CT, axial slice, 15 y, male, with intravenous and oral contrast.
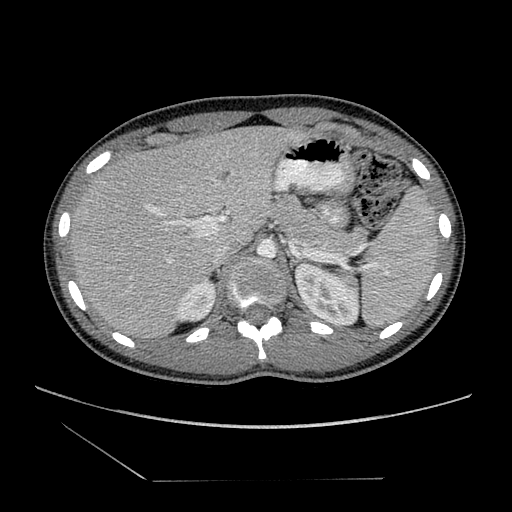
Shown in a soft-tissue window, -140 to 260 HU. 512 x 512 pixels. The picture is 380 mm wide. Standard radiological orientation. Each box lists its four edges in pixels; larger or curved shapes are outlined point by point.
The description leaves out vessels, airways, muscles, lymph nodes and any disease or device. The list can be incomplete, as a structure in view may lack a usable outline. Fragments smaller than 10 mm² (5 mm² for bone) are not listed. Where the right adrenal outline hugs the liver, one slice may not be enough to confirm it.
Outlined structures:
Liver: outline (254, 126) (275, 126) (313, 134) (287, 146) (278, 155) (273, 166) (269, 208) (263, 224) (243, 247) (179, 297) (174, 325) (168, 334) (141, 339) (112, 327) (83, 294) (72, 264) (71, 224) (78, 200) (87, 185) (104, 167) (120, 157)
Right kidney: outline (202, 281) (209, 282) (215, 289) (215, 298) (210, 311) (200, 319) (194, 321) (180, 321) (177, 318) (177, 307) (179, 300) (190, 288)
Spinal canal: outline (256, 302) (263, 304) (268, 309) (268, 318) (264, 323) (253, 324) (249, 322) (247, 319) (246, 310) (248, 306)
Pancreas: outline (280, 195) (294, 195) (311, 214) (330, 228) (348, 232) (355, 227) (367, 230) (369, 239) (366, 246) (356, 254) (336, 254) (306, 249) (294, 244) (285, 236) (271, 215) (272, 204)
Stomach: outline (320, 136) (334, 138) (343, 143) (356, 171) (351, 219) (343, 228) (331, 225) (299, 193) (278, 191) (273, 185) (281, 155) (296, 144)
Left adrenal gland: outline (284, 246) (289, 250) (297, 261) (300, 261) (293, 267) (293, 272) (290, 268) (288, 256) (283, 248)
Left kidney: outline (299, 264) (315, 266) (331, 274) (353, 291) (358, 301) (358, 314) (355, 322) (350, 325) (336, 325) (321, 319) (309, 309) (300, 295) (295, 280) (295, 269)
Spleen: outline (337, 272) (345, 272) (354, 276) (357, 280) (359, 290) (355, 291) (336, 274); outline (415, 185) (422, 188) (435, 215) (438, 234) (435, 268) (422, 295) (409, 311) (391, 323) (370, 327) (361, 313) (362, 255) (407, 190)
Large intestine: outline (357, 149) (369, 150) (398, 161) (402, 165) (409, 183) (399, 196) (387, 219) (379, 228) (374, 230) (366, 227) (356, 214) (358, 169) (352, 153)
Skeleton: outline (64, 213) (66, 213) (69, 216) (70, 226) (68, 232) (65, 235) (61, 236) (58, 231) (58, 225) (60, 218); outline (70, 281) (74, 282) (78, 287) (86, 307) (84, 309) (82, 309) (71, 296) (68, 287) (68, 283); outline (105, 152) (109, 153) (109, 159) (101, 167) (95, 171) (88, 173) (86, 170) (88, 164) (100, 154); outline (114, 332) (120, 333) (129, 338) (134, 343) (133, 346) (126, 346) (116, 341) (112, 335); outline (202, 327) (208, 329) (205, 339) (197, 342) (187, 341) (186, 339) (189, 335); outline (271, 317) (275, 317) (279, 320) (281, 329) (275, 335) (271, 336) (268, 339) (263, 338) (261, 340) (261, 345) (265, 353) (265, 357) (261, 359) (258, 356) (259, 348) (257, 344) (251, 338) (246, 337) (239, 331) (238, 323) (241, 321) (245, 321) (250, 325) (254, 326) (258, 331) (263, 325) (268, 322); left=243, top=296, right=256, bottom=306; outline (313, 321) (325, 324) (331, 328) (331, 333) (318, 334) (312, 331) (310, 323); outline (396, 322) (401, 322) (400, 328) (390, 336) (381, 338) (381, 332) (391, 324); outline (415, 158) (421, 162) (429, 172) (429, 177) (427, 179) (420, 177) (413, 168) (412, 161); outline (438, 273) (440, 273) (442, 276) (441, 283) (437, 291) (428, 299) (427, 295) (429, 286) (434, 276); outline (442, 214) (444, 214) (450, 222) (451, 231) (447, 237) (441, 233) (439, 228) (439, 217)
Outer skin contour: outline (270, 94) (315, 94) (366, 106) (394, 122) (435, 159) (453, 190) (465, 233) (463, 264) (449, 305) (434, 327) (408, 351) (377, 369) (338, 381) (309, 383) (265, 376) (229, 385) (184, 385) (142, 377) (110, 364) (70, 328) (56, 304) (46, 276) (44, 230) (50, 206) (62, 181) (94, 143) (136, 116) (201, 98)